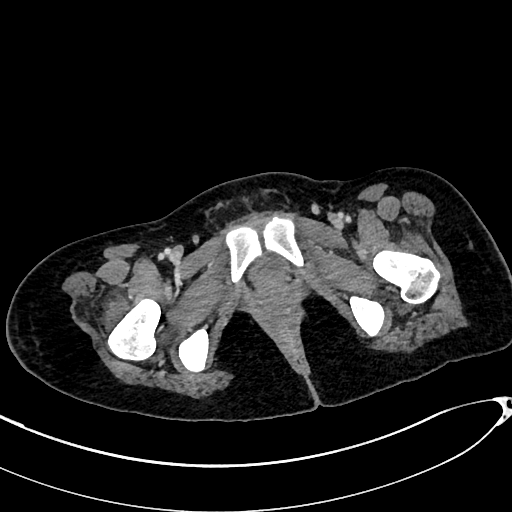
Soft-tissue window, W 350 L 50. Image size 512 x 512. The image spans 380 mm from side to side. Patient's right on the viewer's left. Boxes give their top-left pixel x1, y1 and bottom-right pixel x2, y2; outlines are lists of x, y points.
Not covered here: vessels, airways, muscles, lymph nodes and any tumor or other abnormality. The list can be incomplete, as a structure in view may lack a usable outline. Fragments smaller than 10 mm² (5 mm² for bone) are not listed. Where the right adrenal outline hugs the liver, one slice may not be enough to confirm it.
Axial CT image, 15 y, female, with contrast.
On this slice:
The right proximal femur is at x1=108 y1=299 x2=160 y2=360. Urinary bladder at x1=248 y1=252 x2=290 y2=293. Left proximal femur: x1=372 y1=250 x2=440 y2=304. Other bones at x1=178 y1=330 x2=207 y2=371; x1=226 y1=228 x2=261 y2=281; outline [274, 218, 288, 220, 293, 225, 293, 238, 303, 259, 303, 263, 301, 265, 295, 264, 280, 253, 272, 249, 269, 249, 266, 246, 264, 239, 264, 230, 267, 224]; x1=350 y1=296 x2=383 y2=335. Skin surface at outline [398, 167, 426, 170, 446, 180, 466, 199, 492, 236, 511, 270, 511, 344, 508, 347, 453, 361, 422, 377, 345, 405, 320, 407, 272, 419, 192, 422, 113, 411, 75, 399, 26, 370, 8, 344, 6, 319, 18, 286, 39, 262, 67, 244, 109, 230, 156, 220, 205, 190, 237, 178, 287, 172, 318, 180, 351, 180, 377, 170].